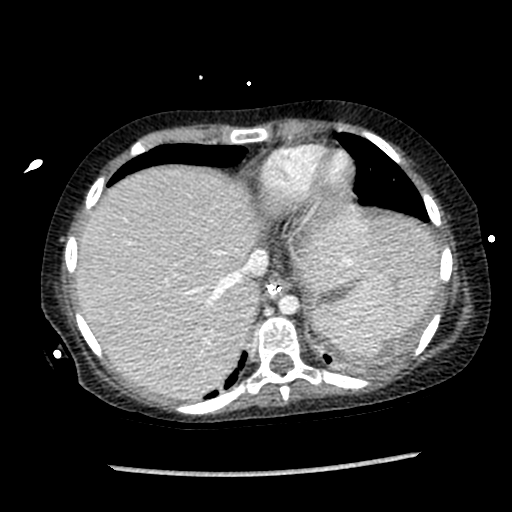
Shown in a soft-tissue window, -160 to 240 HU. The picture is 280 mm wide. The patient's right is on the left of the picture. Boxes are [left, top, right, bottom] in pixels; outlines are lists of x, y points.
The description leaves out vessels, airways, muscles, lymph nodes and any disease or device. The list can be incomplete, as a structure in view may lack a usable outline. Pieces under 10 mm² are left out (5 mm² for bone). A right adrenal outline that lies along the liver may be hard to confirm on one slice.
CT, axial slice, female aged 8, IV and oral contrast given.
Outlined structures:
| Label | Position |
|---|---|
| Liver | outline 164,169 208,172 248,193 259,214 268,251 253,321 233,367 214,388 191,399 159,395 122,376 92,333 77,289 78,247 99,201 110,189 132,176; outline 358,216 398,216 410,220 428,232 437,250 439,271 433,296 416,325 399,340 395,337 397,285 388,269 373,269 318,293 309,289 304,280 302,254 315,230 341,218 |
| Right lung | outline 168,144 241,146 245,149 245,152 238,161 230,165 205,165 171,161 136,169 112,181 112,177 127,162 141,154 149,152 157,146 166,146 |
| Heart | outline 298,140 340,145 353,159 355,175 346,200 297,235 291,218 270,219 267,216 256,193 255,170 259,159 269,148 |
| Esophagus | [266, 271, 291, 298] |
| Spinal canal | [270, 352, 293, 372] |
| Spleen | outline 378,270 388,272 394,282 396,313 393,335 377,354 365,358 354,357 339,351 321,336 312,322 312,313 316,306 343,299 359,281 |
| Left lung | outline 342,132 369,141 403,171 423,202 427,214 425,220 403,211 359,201 354,191 357,173 356,160 338,140 336,136 |
| Bones | [65, 238, 77, 271]; outline 79,315 83,318 95,338 99,346 99,354 93,351 84,338 77,322 77,317; [86, 178, 103, 207]; [132, 142, 144, 154]; outline 278,317 290,322 293,326 299,358 303,364 318,371 322,377 324,372 328,372 356,378 365,383 358,388 344,388 327,383 323,378 315,384 302,377 297,377 284,382 266,382 255,393 245,389 231,401 213,411 186,413 180,410 181,407 234,392 241,385 244,387 246,380 258,370 261,364 258,331 264,322 with a hole 278,351 287,353 294,363 294,368 283,378 269,368 271,357; [230, 128, 266, 142]; [280, 386, 289, 399]; outline 366,133 377,136 388,144 398,155 399,160 396,161 388,155 370,140 365,135; outline 435,316 438,316 439,318 437,327 425,347 417,354 416,350 419,346 422,334; [424, 195, 440, 224]; [440, 249, 452, 279] |
| Skin surface | outline 322,99 370,106 404,122 444,158 472,198 485,239 491,303 485,333 470,361 456,375 438,385 384,403 341,411 223,423 178,423 155,419 113,407 89,392 58,354 56,338 44,314 40,293 48,228 58,200 81,161 109,134 151,114 173,110 257,108 |